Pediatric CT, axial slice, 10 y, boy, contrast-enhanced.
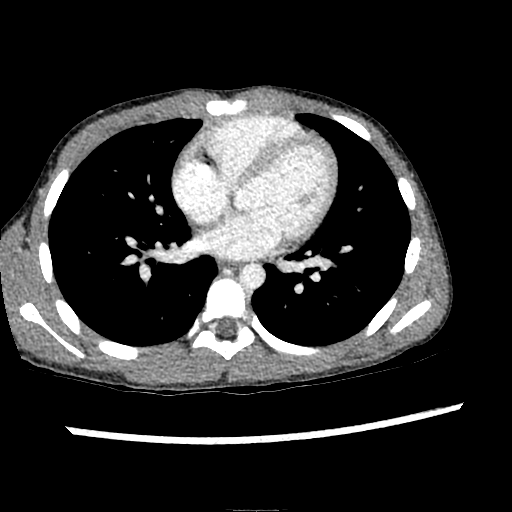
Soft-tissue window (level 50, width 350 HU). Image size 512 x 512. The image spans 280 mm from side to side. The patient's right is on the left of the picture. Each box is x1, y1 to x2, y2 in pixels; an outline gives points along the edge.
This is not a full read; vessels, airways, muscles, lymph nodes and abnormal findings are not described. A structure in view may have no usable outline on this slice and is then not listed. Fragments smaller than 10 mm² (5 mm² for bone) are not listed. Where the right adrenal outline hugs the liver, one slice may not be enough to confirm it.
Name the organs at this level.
Right lung, heart, vertebral canal, esophagus and left lung.
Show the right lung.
Outline [177, 118, 201, 122, 177, 154, 169, 176, 171, 195, 189, 227, 189, 236, 180, 244, 175, 241, 164, 244, 158, 239, 148, 246, 142, 239, 139, 241, 144, 245, 126, 234, 123, 238, 133, 252, 117, 263, 120, 266, 137, 264, 137, 273, 146, 287, 152, 277, 152, 262, 156, 266, 158, 263, 180, 265, 201, 256, 210, 256, 217, 272, 209, 282, 201, 308, 182, 335, 161, 343, 129, 345, 87, 325, 62, 294, 50, 252, 50, 219, 72, 173, 101, 144, 125, 130] with a hole [150, 193, 164, 207, 162, 216, 155, 212, 147, 199].
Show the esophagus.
At x1=217 y1=260 x2=240 y2=271.
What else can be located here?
Heart: outline [247, 115, 276, 116, 309, 128, 329, 144, 337, 165, 331, 203, 314, 231, 297, 248, 256, 260, 223, 258, 205, 251, 176, 202, 172, 188, 176, 160, 202, 128]
Vertebral canal: x1=217 y1=317 x2=237 y2=336
Left lung: outline [301, 114, 328, 118, 364, 140, 393, 175, 409, 217, 409, 242, 403, 258, 403, 272, 395, 290, 356, 333, 324, 345, 303, 345, 277, 337, 260, 322, 252, 306, 253, 294, 266, 281, 266, 265, 273, 265, 283, 274, 303, 274, 312, 269, 307, 274, 312, 282, 318, 282, 322, 272, 338, 266, 321, 253, 322, 246, 313, 254, 306, 249, 302, 259, 289, 257, 305, 246, 324, 225, 338, 191, 336, 152, 323, 135, 298, 120] with a hole [348, 243, 354, 248, 346, 254, 338, 254, 339, 247] with a hole [301, 280, 304, 281, 304, 290, 294, 294, 293, 286]
Bone: outline [25, 303, 31, 303, 36, 308, 45, 323, 63, 340, 79, 350, 83, 354, 83, 357, 79, 357, 70, 351, 40, 324, 24, 318, 19, 312, 19, 309]; x1=39 y1=243 x2=51 y2=282; outline [63, 170, 67, 171, 67, 179, 63, 185, 54, 206, 49, 214, 46, 216, 44, 214, 44, 203, 46, 197, 54, 180]; outline [57, 300, 61, 300, 66, 303, 76, 315, 79, 323, 78, 333, 72, 331, 60, 317, 55, 304]; x1=99 y1=341 x2=137 y2=359; x1=189 y1=320 x2=198 y2=335; outline [245, 326, 251, 331, 254, 338, 249, 345, 237, 351, 229, 359, 226, 359, 221, 354, 208, 347, 193, 346, 195, 339, 202, 331, 210, 331, 214, 335, 215, 339, 219, 342, 228, 341, 233, 343, 237, 340, 240, 329]; x1=202 y1=279 x2=244 y2=322; x1=206 y1=100 x2=245 y2=115; outline [254, 316, 257, 318, 260, 324, 276, 338, 289, 344, 310, 348, 316, 351, 310, 354, 292, 354, 277, 350, 263, 339, 252, 326, 251, 323]; outline [335, 115, 345, 116, 362, 125, 368, 132, 369, 138, 366, 139, 358, 135, 335, 119]; outline [393, 298, 396, 300, 396, 303, 387, 319, 373, 333, 368, 335, 368, 326, 373, 318]; outline [426, 300, 430, 303, 430, 306, 422, 315, 399, 331, 391, 331, 391, 329, 406, 313, 419, 303]; outline [400, 178, 403, 178, 408, 182, 414, 194, 415, 205, 412, 209, 406, 204, 400, 192, 398, 186]; x1=405 y1=237 x2=420 y2=273
Body surface (skin): outline [269, 85, 321, 94, 352, 106, 376, 120, 402, 149, 429, 199, 449, 264, 452, 298, 441, 328, 421, 345, 365, 369, 304, 382, 197, 393, 143, 392, 87, 383, 57, 375, 29, 362, 16, 344, 1, 301, 1, 226, 24, 202, 61, 138, 88, 116, 127, 100, 186, 88, 233, 89]